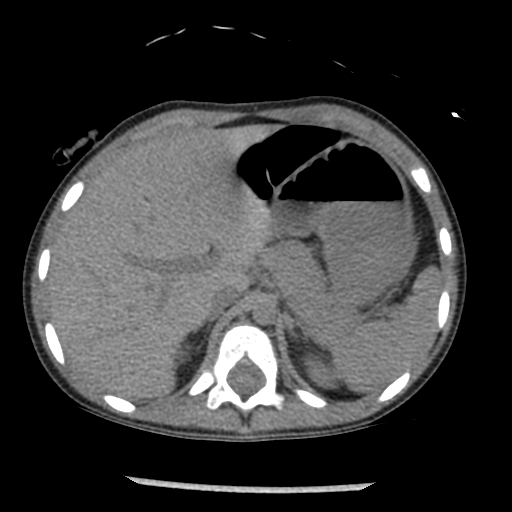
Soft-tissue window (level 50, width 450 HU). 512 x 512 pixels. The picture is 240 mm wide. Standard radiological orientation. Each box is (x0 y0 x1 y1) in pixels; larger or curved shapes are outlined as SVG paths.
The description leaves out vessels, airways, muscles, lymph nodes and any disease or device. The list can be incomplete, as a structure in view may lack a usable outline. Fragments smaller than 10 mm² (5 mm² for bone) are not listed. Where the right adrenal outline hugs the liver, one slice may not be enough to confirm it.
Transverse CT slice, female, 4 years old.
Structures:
The spinal canal is at (227 360 265 395). The liver is at outline M270 124L281 127L240 149L231 168L234 178L271 213V237L251 262L249 284L240 291L233 286L220 289L211 300L207 315L175 346L172 364L176 384L171 391L151 399L133 400L88 383L77 372L62 346L49 298V272L54 247L81 196L109 160L141 140L174 132Z. The spleen is at outline M430 266L438 268L442 281L437 306V333L426 356L382 391L361 393L349 389L330 355L331 349L345 340L358 325L391 318L405 301L418 276Z. Stomach at outline M348 140L376 147L397 166L409 191L413 232V259L406 275L394 286L356 305L345 300L334 285L318 236L312 233L280 235L274 229V201L280 186L309 162Z. The pancreas is at outline M290 241L300 242L309 249L334 293L360 316L359 321L343 338L325 349L311 337L298 319L261 259L263 253L272 246Z. The large intestine is at outline M295 123L333 128L340 131L344 137L286 176L274 188L271 201L267 202L239 180L234 171V160L248 146Z. The right adrenal gland is at outline M217 314L221 315L212 325L205 342L200 347V342L208 326L205 325L195 333L192 332Z. Left adrenal gland at (284 313 295 337). Right kidney: (175 338 196 367). The left kidney is at (300 350 341 391). Bones at (38 250 49 279); (45 324 63 363); (62 182 83 210); (105 395 134 412); (190 372 213 395); outline M246 325L257 328L269 340L276 363L274 392L282 398L279 407L272 403L268 405L258 403L244 409L228 400L211 408L207 405L208 397L210 391L217 385L214 366L218 359L221 343L230 330L237 326Z with a hole M245 351L265 374L266 384L243 403L228 385L226 376Z; (297 390 325 407); (379 373 409 400); (412 168 429 191); (438 292 449 326); (439 228 451 254). Skin surface at outline M306 96L344 98L384 116L423 153L449 197L463 239L467 277L457 330L433 374L404 403L374 423L354 431L303 439L208 441L173 437L105 419L75 403L44 368L28 331L22 301V276L30 239L42 211L64 175L123 120L157 104L174 100L254 103Z.